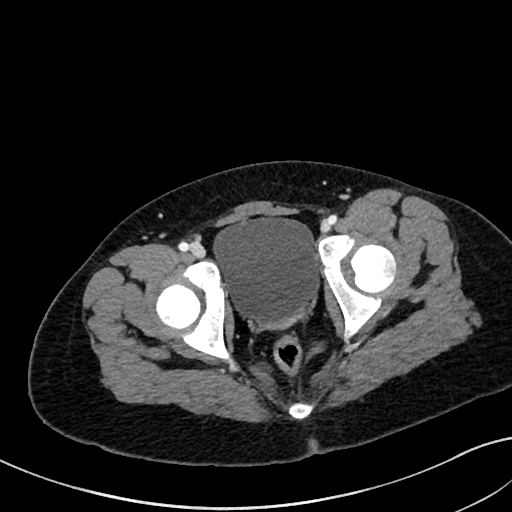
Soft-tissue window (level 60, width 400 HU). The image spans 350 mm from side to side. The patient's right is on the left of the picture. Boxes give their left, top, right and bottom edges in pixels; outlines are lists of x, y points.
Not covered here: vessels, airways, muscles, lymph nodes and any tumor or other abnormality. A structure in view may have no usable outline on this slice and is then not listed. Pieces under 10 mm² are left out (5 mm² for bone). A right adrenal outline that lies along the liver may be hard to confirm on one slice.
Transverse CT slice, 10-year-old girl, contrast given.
Outlined structures:
The bladder is at outline (266, 217) (297, 220) (310, 230) (320, 283) (317, 296) (309, 307) (283, 320) (262, 322) (245, 317) (235, 308) (213, 248) (213, 239) (220, 230) (232, 224). The rectum is at left=274, top=335, right=302, bottom=376. The head of the right femur is at left=156, top=284, right=200, bottom=329. Head of the left femur at left=352, top=245, right=395, bottom=291. The remaining bones are at outline (203, 261) (210, 262) (217, 268) (219, 286) (224, 295) (222, 335) (223, 345) (228, 354) (226, 358) (200, 351) (188, 344) (183, 338) (195, 329) (206, 310) (205, 291) (190, 281) (184, 275) (184, 272) (189, 266); left=290, top=404, right=311, bottom=417; outline (341, 235) (346, 235) (354, 241) (351, 248) (339, 261) (339, 268) (345, 282) (353, 290) (362, 295) (376, 300) (379, 298) (380, 300) (379, 307) (354, 333) (348, 336) (345, 335) (347, 332) (342, 309) (324, 273) (326, 266) (318, 249) (319, 243) (323, 239). Body surface (skin): outline (280, 160) (325, 162) (388, 176) (462, 202) (509, 236) (511, 387) (374, 443) (316, 455) (296, 463) (250, 469) (178, 467) (126, 459) (97, 447) (75, 443) (49, 427) (30, 400) (28, 366) (40, 323) (70, 277) (121, 221) (151, 200) (217, 172).